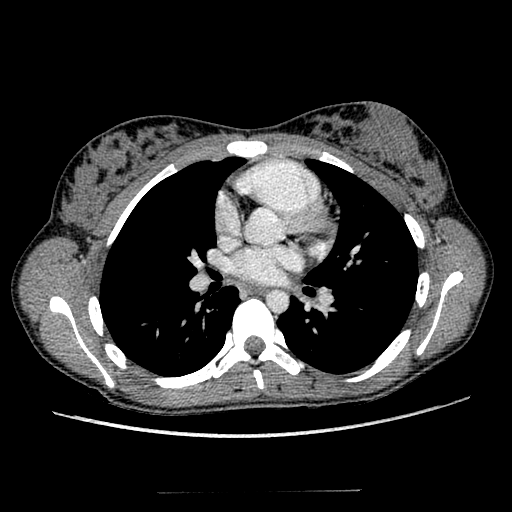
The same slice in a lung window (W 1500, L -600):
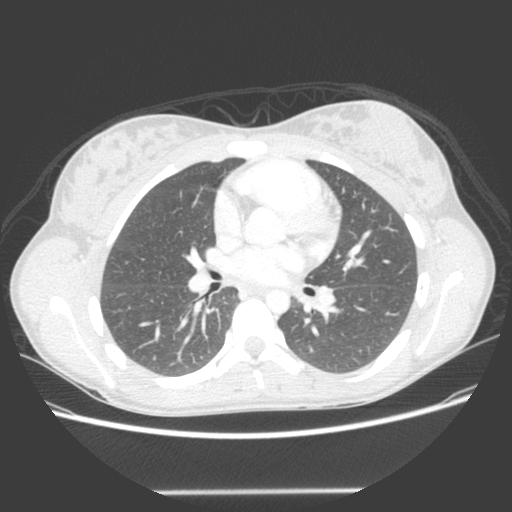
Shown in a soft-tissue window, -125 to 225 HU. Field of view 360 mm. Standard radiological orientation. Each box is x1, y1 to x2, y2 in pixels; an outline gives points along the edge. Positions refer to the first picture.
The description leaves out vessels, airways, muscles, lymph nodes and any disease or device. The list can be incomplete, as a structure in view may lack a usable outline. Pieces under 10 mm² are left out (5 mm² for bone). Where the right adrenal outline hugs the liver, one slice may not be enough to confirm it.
Transverse CT slice, 16-year-old female, with intravenous and oral contrast.
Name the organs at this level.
Right breast, right lung, heart, spinal canal, esophagus, left breast and left lung.
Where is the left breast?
Outline [355, 101, 378, 102, 400, 111, 422, 130, 441, 154, 451, 179, 452, 198, 447, 210, 435, 222, 429, 220, 394, 178, 375, 165, 323, 139, 270, 128, 324, 106].
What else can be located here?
- Right breast: outline [160, 115, 207, 122, 229, 131, 190, 141, 172, 151, 119, 193, 92, 231, 71, 234, 58, 226, 52, 219, 52, 203, 60, 176, 70, 159, 89, 141, 118, 124]
- Right lung: outline [229, 158, 236, 158, 240, 163, 215, 190, 212, 212, 214, 243, 201, 252, 192, 247, 185, 256, 195, 270, 187, 281, 188, 289, 194, 294, 189, 310, 191, 326, 198, 322, 203, 331, 209, 315, 218, 317, 223, 314, 227, 327, 221, 345, 194, 367, 174, 373, 156, 371, 139, 363, 122, 349, 104, 318, 101, 294, 108, 257, 135, 208, 156, 185, 194, 164, 218, 163] with a hole [186, 315, 189, 322, 180, 328, 180, 319]
- Heart: outline [273, 157, 290, 158, 308, 167, 340, 208, 337, 233, 326, 256, 311, 270, 281, 287, 242, 281, 231, 274, 220, 259, 214, 225, 217, 194, 225, 180, 248, 162]
- Spinal canal: x1=245 y1=336 x2=265 y2=355
- Esophagus: x1=252 y1=286 x2=268 y2=296
- Left lung: outline [311, 161, 335, 166, 375, 191, 401, 218, 415, 249, 415, 291, 403, 322, 373, 359, 348, 371, 329, 371, 303, 359, 290, 348, 278, 325, 280, 317, 294, 306, 300, 306, 307, 314, 317, 312, 326, 320, 339, 310, 330, 287, 306, 281, 309, 273, 332, 251, 342, 218, 340, 203, 328, 184, 310, 166] with a hole [366, 232, 368, 235, 359, 254, 363, 258, 362, 263, 344, 270, 348, 251]
- Bones: outline [54, 296, 60, 297, 68, 305, 79, 336, 87, 349, 95, 357, 110, 377, 113, 382, 113, 385, 111, 387, 105, 382, 105, 378, 99, 368, 88, 357, 78, 343, 69, 318, 62, 313, 53, 312, 50, 309, 49, 302, 51, 298]; x1=88 y1=297 x2=102 y2=335; outline [108, 344, 114, 345, 124, 355, 125, 367, 121, 368, 108, 356, 105, 350, 105, 347]; outline [171, 164, 173, 165, 176, 171, 155, 183, 145, 192, 130, 211, 114, 239, 110, 243, 108, 243, 108, 238, 116, 222, 128, 204, 147, 183]; outline [252, 298, 259, 300, 269, 311, 273, 328, 282, 334, 285, 347, 275, 341, 273, 343, 300, 367, 296, 374, 291, 374, 270, 359, 259, 359, 265, 349, 265, 343, 259, 336, 250, 335, 243, 346, 249, 359, 238, 360, 218, 377, 212, 375, 196, 384, 180, 388, 165, 388, 158, 383, 160, 378, 175, 378, 191, 374, 208, 364, 222, 349, 226, 335, 233, 334, 233, 319, 237, 308]; x1=227 y1=141 x2=266 y2=156; x1=253 y1=370 x2=263 y2=388; outline [324, 152, 347, 164, 351, 168, 351, 171, 333, 163, 321, 160, 320, 158]; outline [404, 331, 409, 332, 409, 337, 405, 345, 386, 366, 364, 379, 358, 381, 348, 381, 349, 379, 360, 376, 371, 369, 382, 353]; outline [406, 215, 411, 216, 418, 224, 424, 238, 423, 246, 421, 247, 416, 244, 406, 223]; x1=416 y1=273 x2=429 y2=305; outline [455, 271, 459, 271, 463, 277, 458, 283, 453, 285, 446, 292, 441, 303, 440, 315, 437, 323, 423, 351, 420, 354, 418, 354, 417, 349, 432, 327, 434, 317, 440, 303, 441, 290, 444, 282, 449, 275]
- Skin surface: outline [360, 101, 379, 102, 399, 110, 428, 136, 446, 163, 459, 202, 491, 253, 493, 279, 489, 295, 473, 333, 457, 353, 405, 386, 371, 401, 307, 409, 253, 409, 199, 415, 150, 415, 118, 407, 57, 371, 38, 353, 12, 302, 12, 275, 21, 255, 48, 218, 62, 172, 87, 142, 119, 123, 143, 116, 184, 116, 238, 128, 260, 128, 316, 108]